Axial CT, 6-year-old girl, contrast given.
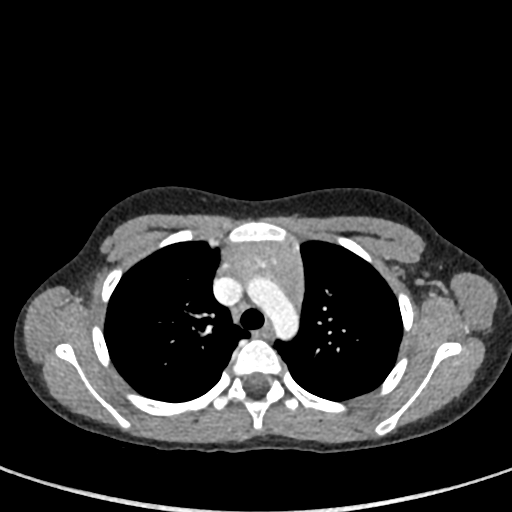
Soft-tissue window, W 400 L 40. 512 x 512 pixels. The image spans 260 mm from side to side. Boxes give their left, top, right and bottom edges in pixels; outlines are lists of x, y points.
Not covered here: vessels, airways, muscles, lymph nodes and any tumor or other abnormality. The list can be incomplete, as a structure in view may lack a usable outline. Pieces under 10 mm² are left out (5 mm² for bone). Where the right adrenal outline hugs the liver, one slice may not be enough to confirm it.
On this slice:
[{"structure": "spinal canal", "location": ["left=243, top=373, right=269, bottom=396"]},
{"structure": "right lung", "location": ["outline (181, 242) (204, 242) (212, 250) (217, 250) (219, 259) (211, 280) (213, 297) (227, 309) (233, 324) (239, 326) (242, 315) (251, 309) (261, 315) (261, 324) (237, 341) (213, 386) (192, 399) (164, 401) (140, 393) (121, 375) (110, 357) (104, 327) (110, 298) (122, 277) (155, 252) with a hole (203, 311) (213, 312) (215, 317) (196, 318) (193, 315) with a hole (208, 323) (213, 325) (212, 332) (202, 336) (200, 333)"], "area": "about 41.4 cm² on this slice"},
{"structure": "left lung", "location": ["outline (309, 242) (338, 246) (366, 262) (387, 285) (399, 309) (401, 337) (391, 368) (378, 385) (352, 397) (328, 399) (305, 389) (292, 376) (276, 346) (278, 342) (289, 344) (300, 331) (306, 295) (301, 248)"], "area": "about 33.6 cm² on this slice"},
{"structure": "thymus", "location": ["outline (266, 240) (290, 244) (301, 257) (303, 290) (299, 313) (286, 293) (265, 275) (256, 273) (245, 284) (234, 277) (225, 275) (229, 265) (223, 260) (223, 247) (239, 242)"], "area": "about 8.6 cm² on this slice"},
{"structure": "esophagus", "location": ["left=257, top=324, right=273, bottom=340"]},
{"structure": "skeleton", "location": ["outline (64, 343) (69, 344) (71, 346) (77, 364) (90, 386) (106, 403) (111, 406) (120, 416) (129, 423) (127, 427) (122, 426) (115, 417) (94, 396) (82, 379) (77, 368) (67, 360) (57, 355) (55, 349) (60, 344)", "outline (95, 327) (98, 328) (101, 332) (105, 343) (108, 355) (106, 365) (104, 365) (99, 360) (94, 348) (92, 331)", "left=102, top=270, right=121, bottom=301", "outline (224, 372) (228, 376) (229, 382) (216, 396) (218, 398) (226, 398) (236, 378) (239, 379) (245, 395) (242, 399) (233, 396) (228, 398) (225, 404) (219, 409) (214, 405) (214, 401) (211, 400) (204, 407) (198, 409) (187, 409) (171, 415) (154, 415) (139, 408) (128, 397) (129, 395) (136, 395) (150, 400) (172, 404) (189, 402) (199, 398) (214, 387) (221, 379)", "left=163, top=232, right=190, bottom=244", "left=230, top=222, right=285, bottom=241", "left=234, top=340, right=280, bottom=373", "outline (274, 381) (277, 381) (279, 383) (283, 389) (283, 394) (268, 405) (261, 418) (261, 426) (259, 428) (256, 428) (254, 427) (253, 416) (248, 410) (246, 402) (266, 402) (266, 396)", "outline (286, 372) (289, 374) (295, 383) (305, 391) (319, 398) (340, 404) (343, 407) (343, 409) (338, 412) (328, 412) (313, 407) (305, 406) (286, 385) (284, 381) (284, 376)", "left=286, top=399, right=297, bottom=409", "left=339, top=238, right=370, bottom=260", "outline (447, 342) (458, 343) (461, 346) (461, 350) (457, 354) (448, 356) (438, 363) (431, 373) (426, 384) (399, 416) (395, 425) (388, 431) (379, 434) (376, 431) (378, 425) (397, 412) (416, 392) (431, 369) (438, 348) (443, 343)", "outline (403, 359) (406, 360) (406, 365) (399, 381) (390, 391) (387, 393) (382, 393) (383, 384) (385, 380) (396, 365)", "left=399, top=294, right=413, bottom=329"]},
{"structure": "outer skin contour", "location": ["outline (163, 186) (189, 187) (250, 200) (325, 188) (353, 187) (384, 192) (405, 202) (444, 237) (481, 263) (510, 292) (510, 364) (481, 400) (450, 425) (411, 443) (361, 453) (331, 455) (273, 449) (162, 451) (98, 435) (70, 423) (39, 399) (20, 370) (14, 349) (18, 316) (33, 292) (78, 252) (113, 206) (132, 194)"]}]